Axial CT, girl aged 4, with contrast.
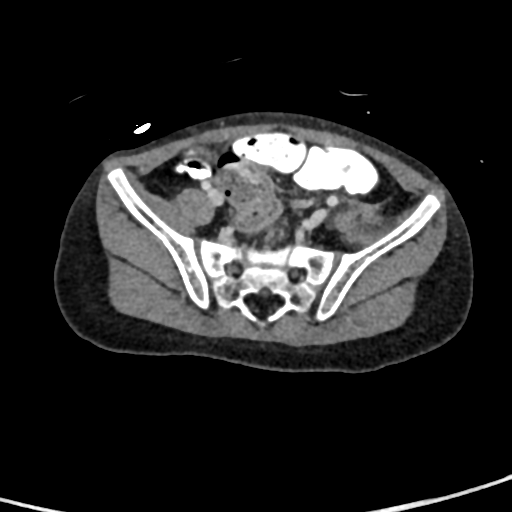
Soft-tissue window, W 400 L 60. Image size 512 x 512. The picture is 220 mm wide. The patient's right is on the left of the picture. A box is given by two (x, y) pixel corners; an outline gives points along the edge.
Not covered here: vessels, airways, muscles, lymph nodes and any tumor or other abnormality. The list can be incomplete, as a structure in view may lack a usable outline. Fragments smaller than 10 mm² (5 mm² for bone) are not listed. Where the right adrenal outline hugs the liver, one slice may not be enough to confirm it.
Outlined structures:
[{"structure": "small intestine", "location": ["outline (193, 144) (208, 144) (213, 146) (217, 150) (213, 174) (210, 178) (197, 180) (187, 174) (176, 173) (173, 170) (173, 166) (182, 159) (183, 152)"]},
{"structure": "large intestine", "location": ["outline (265, 132) (291, 134) (306, 145) (308, 152) (317, 145) (354, 150) (375, 166) (377, 184) (362, 195) (352, 195) (340, 188) (311, 191) (294, 181) (293, 176) (301, 165) (288, 173) (277, 173) (271, 178) (271, 184) (283, 206) (287, 220) (285, 230) (277, 236) (242, 233) (231, 224) (228, 203) (213, 183) (216, 161) (221, 150) (233, 140)", "(290, 198)-(313, 209)"]},
{"structure": "skeleton", "location": ["outline (118, 168) (123, 172) (138, 197) (160, 220) (175, 232) (193, 241) (194, 253) (207, 284) (208, 304) (206, 307) (201, 307) (191, 298) (169, 250) (127, 208) (112, 185) (108, 174)", "outline (204, 240) (227, 245) (240, 253) (240, 257) (222, 265) (228, 276) (236, 278) (252, 267) (263, 270) (278, 269) (291, 283) (302, 285) (308, 276) (306, 268) (288, 263) (295, 247) (331, 252) (333, 258) (331, 268) (314, 299) (302, 310) (289, 309) (277, 318) (269, 320) (269, 317) (285, 305) (286, 299) (267, 287) (247, 292) (241, 300) (255, 318) (253, 320) (236, 305) (224, 307) (220, 304) (214, 288) (216, 280) (206, 271) (202, 261) (201, 243)", "(248, 248)-(289, 265)", "outline (428, 195) (434, 196) (439, 202) (439, 206) (426, 222) (413, 235) (372, 260) (352, 282) (334, 312) (324, 319) (319, 319) (317, 317) (318, 306) (322, 301) (326, 287) (340, 264) (342, 256) (357, 253) (385, 237) (401, 225)"]},
{"structure": "outer skin contour", "location": ["outline (252, 110) (299, 112) (340, 122) (406, 152) (441, 179) (461, 213) (473, 256) (471, 304) (463, 326) (450, 340) (428, 353) (372, 371) (290, 373) (190, 355) (134, 355) (110, 351) (89, 343) (72, 329) (56, 299) (54, 266) (66, 216) (90, 173) (105, 158) (125, 148) (195, 122)"]}]